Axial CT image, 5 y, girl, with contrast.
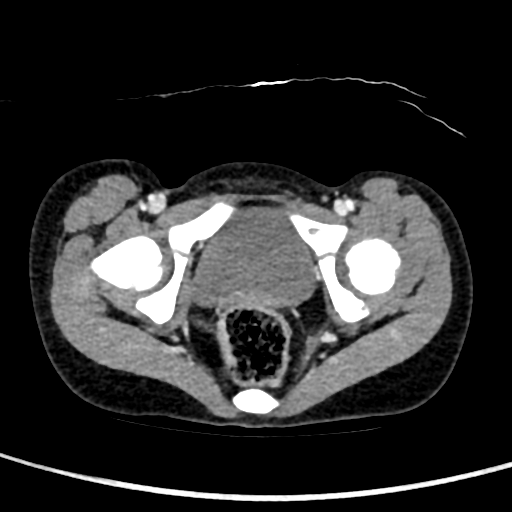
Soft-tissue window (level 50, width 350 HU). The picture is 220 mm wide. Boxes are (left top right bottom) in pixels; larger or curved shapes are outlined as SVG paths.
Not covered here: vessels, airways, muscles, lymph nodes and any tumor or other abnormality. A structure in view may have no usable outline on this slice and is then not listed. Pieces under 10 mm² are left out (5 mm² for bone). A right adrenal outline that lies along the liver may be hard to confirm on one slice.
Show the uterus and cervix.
Outline M245 289L258 291L289 306L286 308L279 309L259 302H240L225 307H222L220 305V300L225 296Z.
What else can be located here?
- Right proximal femur: outline M137 236H145L153 240L161 253L162 272L159 281L155 285L144 290L123 289L107 282L93 271L90 264L97 257L124 240Z
- Urinary bladder: outline M246 206L287 210L288 218L311 259L315 290L305 299L280 300L248 287L225 294L210 307L199 306L192 299V285L200 257L234 211Z
- Rectum: outline M244 303L261 304L274 309L287 326L290 340L288 362L281 383L274 387L240 385L232 378L226 366L218 334V319L228 307Z
- Left proximal femur: outline M376 238L385 240L395 248L400 258V265L394 273L393 284L388 290L381 293L369 294L358 290L351 283L345 256L355 244Z
- Other bones: outline M174 252H177L187 258V261L179 283L171 317L163 323H157L140 311L136 307V303L140 298L149 296L159 291L169 282L175 268Z; outline M217 203H222L232 208L228 217L217 230L209 237L197 239L191 245L187 253L173 249L168 238L170 229L174 226L181 225L195 219Z; outline M249 389L261 390L274 399L277 402V405L265 413H256L241 410L236 406L233 399L240 392Z; outline M293 215H299L320 223L344 226L347 230L336 251L318 255L299 234L291 219V216Z; outline M326 256H333L334 258V270L339 284L363 302L364 304L361 308L363 310L367 309L368 311L365 316L350 322L343 319L335 309L319 266V261Z
- Outer skin contour: outline M108 158L141 163L162 179L174 183L221 164L264 162L328 183L365 171L386 170L427 184L441 196L455 216L465 241L472 274L470 320L461 351L446 381L424 403L403 413L282 429L215 427L159 417L125 415L85 401L59 376L42 343L30 294L28 252L34 217L49 187L75 166Z